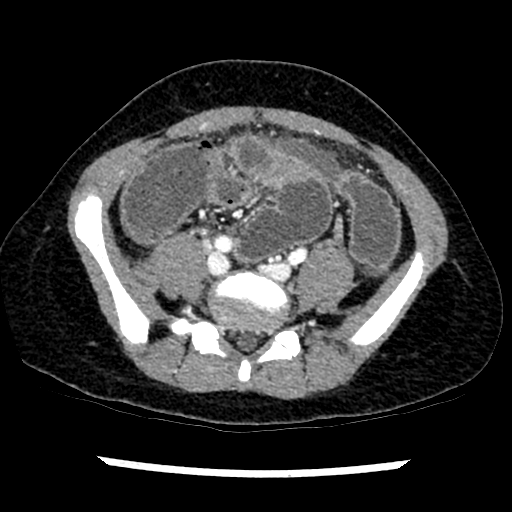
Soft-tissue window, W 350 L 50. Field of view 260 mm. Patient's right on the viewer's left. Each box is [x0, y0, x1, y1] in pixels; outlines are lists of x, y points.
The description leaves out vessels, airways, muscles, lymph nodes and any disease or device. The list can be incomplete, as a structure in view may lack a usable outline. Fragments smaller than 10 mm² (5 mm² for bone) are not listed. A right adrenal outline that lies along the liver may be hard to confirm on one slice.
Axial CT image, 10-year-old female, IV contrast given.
On this slice:
Large bowel: outline 198,141 210,142 223,159 223,168 213,179 208,193 162,242 147,246 134,241 120,221 120,199 129,176 152,152 172,144; outline 348,169 356,170 383,188 399,211 400,229 395,254 391,263 378,272 361,269 350,257 352,204 332,188 334,180
Small bowel: outline 244,135 265,138 305,161 320,175 332,200 331,220 323,234 258,261 234,257 232,247 244,226 274,201 274,194 260,188 234,210 208,201 220,174 240,172 229,157 226,144 229,139
Bone: outline 89,196 95,196 101,202 101,231 109,263 122,287 147,320 147,337 142,342 134,343 123,334 108,281 93,254 76,234 75,220 78,206; outline 181,319 185,320 190,324 195,324 199,322 207,322 211,324 217,330 217,341 222,353 220,355 215,353 202,353 194,346 192,342 192,336 189,332 175,332 172,328 172,325; outline 247,272 270,280 283,292 286,299 285,302 275,309 267,309 254,304 248,299 220,294 220,287 227,279 237,274; [238, 361, 249, 380]; outline 288,330 293,331 297,336 299,343 298,352 288,359 270,359 262,361 260,359 261,356 270,348 275,337 279,333; outline 418,254 421,256 423,262 421,275 414,289 394,319 385,331 373,341 366,344 355,343 352,339 353,336 398,286 407,273 414,258
Body surface (skin): outline 225,59 291,62 317,68 345,80 377,103 443,175 471,221 493,266 501,293 502,315 497,338 486,363 473,378 435,398 384,413 288,425 234,426 164,415 97,399 56,381 26,362 1,300 1,237 69,156 138,93 188,66